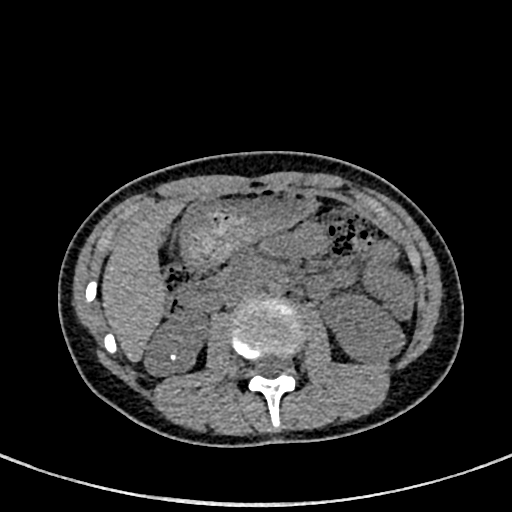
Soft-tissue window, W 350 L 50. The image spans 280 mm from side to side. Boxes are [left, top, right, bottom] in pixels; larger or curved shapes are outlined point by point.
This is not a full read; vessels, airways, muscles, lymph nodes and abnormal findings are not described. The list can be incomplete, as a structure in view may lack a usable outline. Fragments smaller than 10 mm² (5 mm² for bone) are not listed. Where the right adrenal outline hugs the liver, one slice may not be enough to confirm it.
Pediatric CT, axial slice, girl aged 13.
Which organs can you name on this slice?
Liver, gallbladder, stomach, duodenum, small intestine, large intestine, right kidney and left kidney.
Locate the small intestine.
Outline 311,218 322,222 326,251 338,262 358,263 382,239 397,243 400,247 397,261 414,283 412,294 404,300 390,302 364,289 351,288 327,293 314,302 305,292 302,272 297,264 265,255 232,259 259,240; 20.2 cm².
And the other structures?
Liver: outline 172,198 182,198 185,202 180,211 162,225 157,235 163,311 140,358 132,363 106,311 102,294 104,273 114,243 125,224 140,210; 21.6 cm²
Gallbladder: [159, 220, 171, 244]
Stomach: outline 262,187 308,192 316,199 315,209 292,225 254,240 213,267 198,267 186,260 179,234 184,210 192,197 215,191; 21.6 cm²
Duodenum: outline 258,259 273,260 291,265 294,267 295,272 287,276 250,276 240,282 225,302 212,312 200,312 186,309 182,306 182,297 190,286 217,274 232,264; 7.7 cm²
Large intestine: outline 172,259 183,260 190,266 202,270 203,273 197,281 191,283 184,289 179,300 178,308 171,313 167,313 165,310 165,289 162,280 162,268 165,262; [327, 203, 377, 259]; outline 412,297 415,299 415,301 413,312 409,320 403,321 398,319 390,313 385,307 385,304 396,304 406,302; 11.6 cm²
Right kidney: outline 184,312 201,314 207,320 207,332 197,359 193,366 184,373 161,377 150,375 144,366 144,356 152,336 166,320; 9.1 cm²
Left kidney: outline 339,293 365,296 395,320 405,335 405,344 395,357 384,361 359,362 342,353 336,343 335,334 324,321 319,309 320,303 325,298; 12.7 cm²
Bones: [86, 282, 96, 301]; [104, 334, 115, 352]; [233, 338, 259, 358]; outline 257,375 272,380 281,375 285,375 292,377 294,380 294,388 292,390 283,392 279,397 279,424 276,426 272,422 268,401 265,395 259,390 251,390 249,388 250,381
Skin surface: outline 262,150 308,152 350,162 381,176 419,207 443,238 459,277 464,307 459,348 447,374 423,400 390,421 366,431 323,441 251,447 208,447 170,439 118,412 98,397 81,377 59,320 58,280 62,261 72,237 86,217 124,184 154,170 196,158